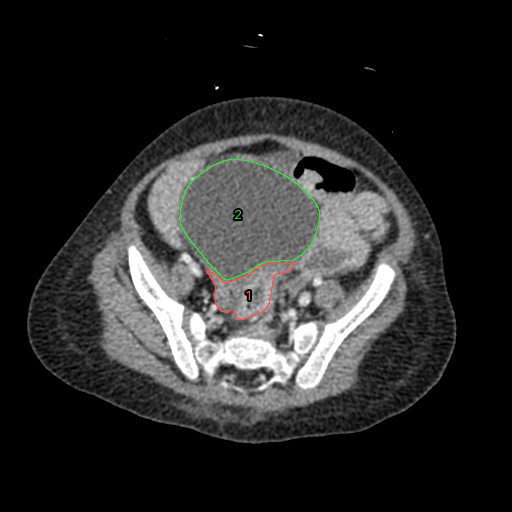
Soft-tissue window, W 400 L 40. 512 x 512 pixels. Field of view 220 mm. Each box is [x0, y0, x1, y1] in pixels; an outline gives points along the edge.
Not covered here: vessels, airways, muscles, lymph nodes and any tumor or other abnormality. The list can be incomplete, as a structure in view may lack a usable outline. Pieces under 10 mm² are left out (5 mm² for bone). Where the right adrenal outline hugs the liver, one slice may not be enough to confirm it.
CT, axial slice, girl under 2 years old, with intravenous contrast.
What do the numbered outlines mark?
1: large intestine
2: urinary bladder
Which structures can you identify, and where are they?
Small intestine at outline 198,159 204,160 205,164 190,177 183,187 177,207 176,220 181,234 181,248 177,251 167,245 155,229 149,213 148,197 154,183 166,170 175,164; outline 309,154 349,167 357,178 355,194 371,191 388,204 389,211 384,217 390,229 384,242 377,243 363,229 359,230 369,245 369,254 365,263 355,271 312,278 303,276 299,271 299,262 313,246 322,217 315,196 290,174 292,165. Urinary bladder at outline 228,159 248,160 276,170 297,183 314,200 319,210 317,230 311,244 297,258 266,261 241,275 224,279 187,237 179,219 187,186 210,166. Large intestine: outline 286,262 295,263 285,273 277,273 274,276 269,303 262,312 240,319 236,317 233,310 225,312 217,307 214,298 215,285 206,270 216,274 224,282 228,282 249,274 265,263. The bones are at outline 131,246 134,246 138,251 164,293 183,306 181,328 191,346 191,352 197,367 197,374 193,378 188,376 176,362 168,337 159,320 134,285 129,264 129,248; outline 194,314 200,317 205,326 203,339 207,343 197,350 197,356 201,358 203,362 207,362 219,350 221,345 223,346 233,338 247,338 267,342 274,349 276,354 285,358 289,366 292,365 290,373 288,374 282,370 282,365 279,361 276,363 276,371 267,365 241,367 233,362 222,359 217,362 210,373 196,357 196,348 201,341 195,337 191,330 190,320; [292, 323, 317, 353]; outline 382,264 387,265 394,273 385,295 378,305 341,341 318,382 312,387 302,387 297,381 298,373 318,344 326,325 342,318 358,303 369,289 379,266. Skin surface at outline 248,96 306,100 335,110 356,122 398,162 420,194 435,225 455,317 453,350 437,382 419,400 371,427 344,434 278,442 229,441 141,417 80,391 49,371 30,343 28,309 40,276 128,163 156,136 187,114 215,102.